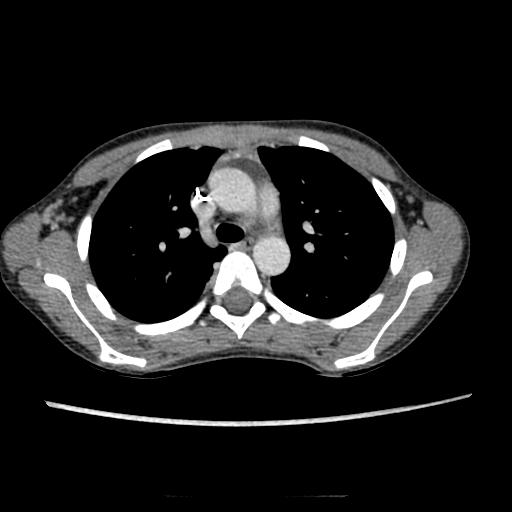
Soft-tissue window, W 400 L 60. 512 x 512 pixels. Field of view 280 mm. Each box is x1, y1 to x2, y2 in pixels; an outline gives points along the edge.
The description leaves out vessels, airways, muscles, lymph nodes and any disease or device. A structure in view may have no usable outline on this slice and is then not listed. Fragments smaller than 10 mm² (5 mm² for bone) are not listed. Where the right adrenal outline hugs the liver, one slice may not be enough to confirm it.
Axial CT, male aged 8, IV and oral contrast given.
Outlined structures:
- Right lung: outline [180, 148, 215, 148, 220, 153, 211, 164, 205, 180, 189, 194, 189, 208, 196, 224, 192, 228, 181, 225, 173, 229, 179, 240, 184, 240, 193, 231, 206, 246, 213, 250, 223, 248, 225, 254, 211, 264, 211, 273, 201, 292, 184, 311, 168, 319, 139, 321, 121, 313, 98, 286, 90, 263, 92, 225, 100, 207, 128, 171, 155, 154] with a hole [161, 240, 167, 246, 163, 254, 157, 249] with a hole [169, 269, 172, 274, 165, 286, 163, 277]
- Vertebral canal: x1=223 y1=287 x2=251 y2=313
- Esophagus: x1=228 y1=241 x2=246 y2=253
- Left lung: outline [284, 146, 313, 148, 334, 156, 371, 186, 389, 214, 393, 247, 387, 268, 365, 299, 344, 313, 331, 317, 310, 315, 285, 303, 272, 286, 272, 279, 290, 265, 292, 251, 284, 229, 280, 190, 258, 151, 261, 147, 277, 150] with a hole [304, 219, 311, 220, 314, 228, 323, 235, 306, 234, 301, 229] with a hole [306, 241, 314, 243, 316, 249, 312, 254, 302, 247]
- Bone: outline [47, 273, 56, 274, 66, 280, 69, 284, 71, 296, 77, 308, 100, 337, 112, 349, 127, 356, 143, 358, 146, 362, 145, 364, 143, 366, 139, 366, 131, 363, 114, 363, 103, 361, 100, 358, 102, 350, 98, 338, 76, 313, 66, 295, 61, 290, 46, 284, 44, 281, 44, 275]; x1=77 y1=217 x2=91 y2=259; outline [88, 285, 94, 286, 102, 294, 111, 312, 114, 315, 113, 319, 106, 317, 96, 307, 87, 291]; x1=137 y1=140 x2=171 y2=160; outline [202, 301, 204, 302, 204, 304, 201, 311, 189, 325, 164, 334, 155, 335, 143, 334, 137, 329, 140, 325, 150, 325, 172, 320, 195, 307]; outline [256, 302, 260, 302, 263, 304, 265, 309, 244, 330, 241, 337, 239, 338, 237, 334, 229, 326, 217, 317, 215, 317, 210, 311, 213, 305, 218, 305, 222, 307, 230, 316, 244, 317, 250, 312, 251, 308]; x1=214 y1=251 x2=261 y2=295; outline [266, 290, 290, 308, 305, 314, 311, 317, 312, 319, 305, 319, 299, 323, 288, 321, 267, 300, 264, 294]; x1=269 y1=314 x2=279 y2=323; x1=299 y1=136 x2=327 y2=150; outline [375, 295, 381, 296, 380, 303, 367, 317, 359, 323, 345, 328, 336, 328, 332, 325, 335, 319, 350, 312]; outline [421, 271, 428, 271, 432, 275, 432, 280, 428, 283, 419, 285, 410, 293, 401, 311, 383, 331, 377, 341, 373, 350, 374, 356, 370, 360, 363, 363, 339, 368, 337, 367, 335, 364, 337, 360, 361, 353, 369, 347, 384, 324, 400, 306, 406, 294, 406, 290, 410, 280]; x1=372 y1=179 x2=394 y2=211; x1=391 y1=240 x2=406 y2=274
- Body surface (skin): outline [276, 119, 323, 120, 366, 134, 385, 148, 416, 181, 452, 206, 465, 223, 469, 235, 469, 258, 458, 288, 429, 325, 388, 362, 370, 370, 324, 375, 287, 361, 239, 358, 144, 376, 121, 375, 93, 367, 77, 357, 1, 284, 1, 228, 50, 191, 98, 146, 121, 134, 158, 124]